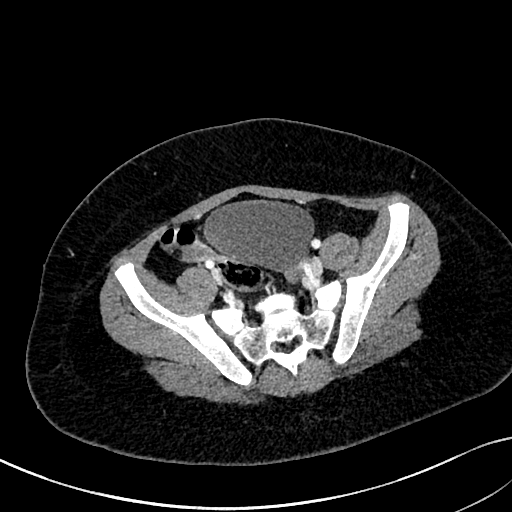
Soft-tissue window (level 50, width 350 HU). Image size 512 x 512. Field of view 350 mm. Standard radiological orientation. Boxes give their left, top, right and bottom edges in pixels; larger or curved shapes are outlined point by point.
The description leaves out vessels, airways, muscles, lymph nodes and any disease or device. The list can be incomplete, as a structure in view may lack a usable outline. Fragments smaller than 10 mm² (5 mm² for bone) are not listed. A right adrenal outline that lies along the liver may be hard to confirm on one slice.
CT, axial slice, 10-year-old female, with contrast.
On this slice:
The small bowel is at left=158, top=223, right=196, bottom=250. The large bowel is at left=216, top=258, right=264, bottom=292. Bladder at outline (254, 199) (292, 203) (310, 214) (314, 233) (299, 281) (292, 282) (276, 269) (230, 255) (204, 236) (204, 223) (217, 207). The bone is at outline (127, 263) (133, 265) (133, 270) (143, 288) (161, 306) (184, 317) (203, 314) (209, 326) (250, 373) (250, 381) (242, 384) (230, 379) (181, 334) (143, 314) (133, 304) (115, 274) (120, 266); outline (334, 281) (339, 283) (341, 291) (331, 309) (334, 317) (327, 340) (322, 347) (307, 350) (305, 359) (297, 365) (295, 373) (271, 357) (257, 365) (250, 361) (234, 343) (236, 336) (225, 332) (212, 317) (215, 310) (234, 307) (241, 311) (241, 322) (245, 328) (259, 327) (264, 323) (265, 314) (257, 306) (275, 294) (291, 297) (292, 308) (307, 316) (320, 309) (315, 296) (317, 289) with a hole (296, 334) (302, 336) (302, 344) (289, 354) (271, 349) (274, 341) (289, 341); outline (399, 202) (408, 206) (407, 235) (404, 247) (374, 292) (355, 348) (350, 356) (340, 363) (334, 359) (333, 353) (338, 342) (342, 312) (346, 303) (346, 280) (349, 277) (360, 276) (372, 268) (388, 236) (390, 227) (388, 207). Body surface (skin) at outline (257, 118) (316, 124) (403, 150) (436, 170) (510, 238) (510, 377) (468, 403) (374, 441) (338, 453) (265, 467) (231, 469) (210, 464) (138, 461) (85, 445) (65, 435) (42, 414) (26, 378) (26, 347) (38, 303) (42, 271) (62, 226) (102, 179) (144, 150) (193, 130).